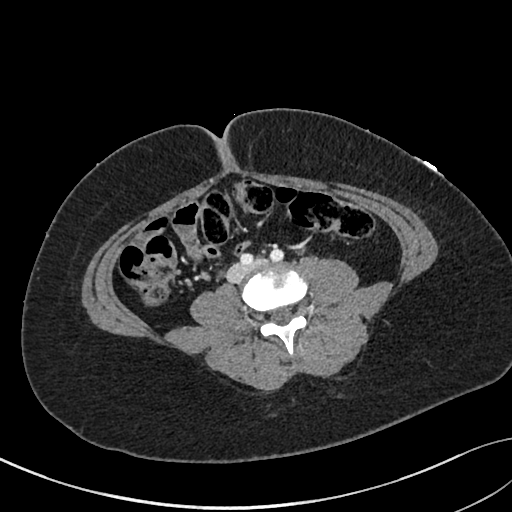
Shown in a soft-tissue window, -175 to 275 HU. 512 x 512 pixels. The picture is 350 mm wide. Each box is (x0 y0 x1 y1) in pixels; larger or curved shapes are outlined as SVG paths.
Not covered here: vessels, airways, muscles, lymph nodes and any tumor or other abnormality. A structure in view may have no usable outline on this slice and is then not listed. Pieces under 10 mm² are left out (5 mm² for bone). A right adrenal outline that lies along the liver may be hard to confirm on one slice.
Axial CT image, girl aged 10, contrast given.
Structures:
[{"structure": "small bowel", "location": ["outline M194 200L198 202L196 236L204 245L218 249L221 252L219 258L211 260L191 259L184 249L180 238L169 225L164 231L151 234L143 247L130 242L133 236L151 219L163 213L173 212L180 206Z", "(234 239 251 257)"]},
{"structure": "large bowel", "location": ["outline M160 234L169 238L173 243L177 255V272L169 284L166 302L157 307H149L142 301L136 288L121 275L118 259L126 245L130 244L143 249L153 236Z", "(200 188 234 245)", "outline M243 178L263 182L273 193L277 186L325 190L371 212L377 220V226L363 239L344 237L334 230L306 229L294 223L286 204L278 202L275 198L266 213H250L241 206L232 191L234 184Z"]},
{"structure": "bone", "location": ["(242 272 306 310)", "outline M298 316H302L305 319L306 323L303 327L298 328L294 332L293 351L291 353L288 351L283 340L278 335L270 334L265 336L260 330L264 324L268 323H273L278 326L287 325L293 318Z"]},
{"structure": "body surface (skin)", "location": ["outline M269 108L320 112L368 130L432 165L477 207L510 248V370L484 387L380 431L332 447L286 457L237 463H158L92 445L58 421L41 404L30 385L22 357V310L26 289L54 216L89 171L129 142L179 124L219 132L242 114Z"]}]